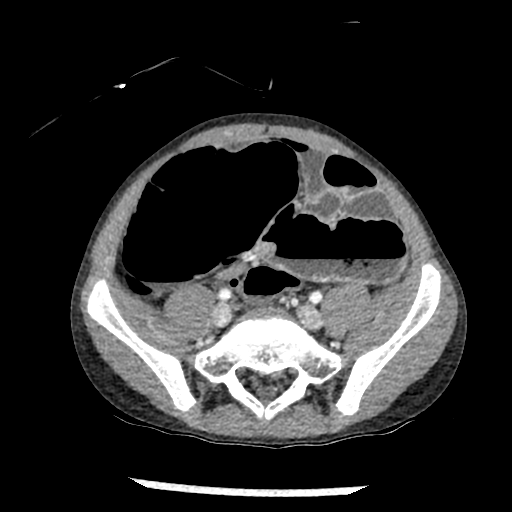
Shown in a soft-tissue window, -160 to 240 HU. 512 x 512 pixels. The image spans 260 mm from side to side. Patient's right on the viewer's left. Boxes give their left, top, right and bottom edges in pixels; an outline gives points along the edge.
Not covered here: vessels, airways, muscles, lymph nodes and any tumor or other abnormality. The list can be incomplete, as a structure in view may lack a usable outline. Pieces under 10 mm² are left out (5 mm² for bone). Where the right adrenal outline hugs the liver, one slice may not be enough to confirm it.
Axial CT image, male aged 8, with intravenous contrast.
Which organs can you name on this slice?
Large intestine and small intestine.
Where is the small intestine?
At left=219, top=263, right=245, bottom=278; outline (262, 136) (280, 136) (329, 148) (359, 161) (372, 172) (395, 207) (405, 236) (407, 259) (397, 279) (385, 284) (316, 281) (257, 255) (256, 247) (272, 222) (292, 202) (301, 203) (305, 193) (304, 165) (292, 144) (278, 138) (255, 139) (235, 147) (222, 143) (236, 138).
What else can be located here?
- Large intestine: outline (262, 140) (283, 142) (297, 152) (301, 162) (301, 181) (296, 196) (270, 221) (252, 249) (232, 265) (215, 269) (157, 297) (144, 298) (130, 292) (122, 279) (122, 240) (136, 200) (156, 170) (172, 156) (189, 148) (212, 144) (235, 149); left=227, top=265, right=302, bottom=310
- Bones: outline (100, 280) (105, 281) (110, 297) (127, 326) (142, 341) (158, 351) (174, 357) (179, 362) (186, 385) (195, 400) (189, 408) (186, 410) (179, 409) (174, 404) (166, 387) (144, 360) (90, 315) (87, 310) (88, 299) (95, 284); outline (272, 318) (296, 324) (320, 346) (337, 355) (341, 366) (320, 383) (310, 382) (302, 396) (267, 419) (263, 415) (259, 417) (234, 397) (225, 383) (211, 381) (195, 367) (195, 360) (199, 353) (215, 345) (239, 323) with a hole (239, 366) (267, 373) (292, 366) (299, 375) (288, 390) (264, 409) (237, 380) (234, 370); outline (426, 264) (430, 264) (437, 270) (440, 276) (439, 297) (434, 312) (426, 323) (402, 344) (373, 378) (364, 390) (358, 408) (352, 414) (344, 414) (336, 404) (343, 393) (356, 360) (384, 344) (399, 328) (414, 302) (420, 284) (422, 267)
- Skin surface: outline (253, 112) (308, 118) (348, 138) (409, 192) (453, 269) (465, 303) (463, 350) (442, 393) (413, 419) (376, 433) (320, 445) (259, 447) (215, 443) (159, 429) (125, 414) (97, 390) (86, 374) (72, 336) (71, 299) (88, 240) (107, 203) (136, 168) (187, 130) (220, 116)